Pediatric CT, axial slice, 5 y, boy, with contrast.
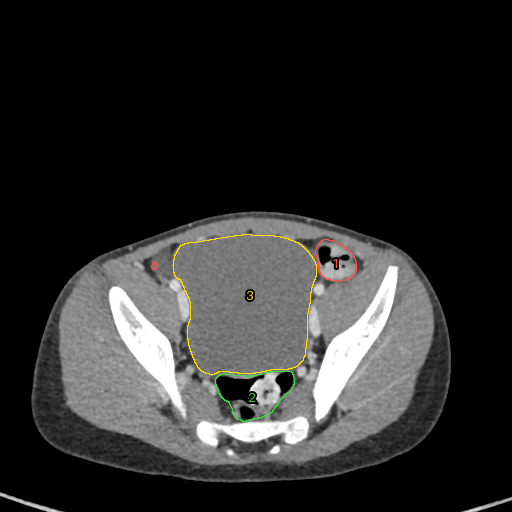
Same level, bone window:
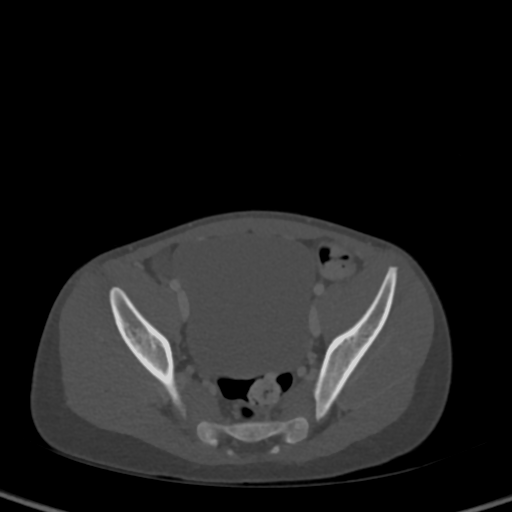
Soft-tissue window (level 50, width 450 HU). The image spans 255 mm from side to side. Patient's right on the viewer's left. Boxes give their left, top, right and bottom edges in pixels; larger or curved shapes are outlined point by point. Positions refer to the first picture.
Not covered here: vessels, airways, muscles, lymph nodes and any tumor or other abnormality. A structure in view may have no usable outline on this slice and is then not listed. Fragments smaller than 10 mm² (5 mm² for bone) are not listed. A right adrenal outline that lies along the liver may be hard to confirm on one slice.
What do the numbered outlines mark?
1: large intestine
2: rectum
3: urinary bladder
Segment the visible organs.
- Large intestine: left=151, top=262, right=156, bottom=269; left=315, top=239, right=356, bottom=281; 3.5 cm²
- Urinary bladder: outline (242, 234) (288, 238) (301, 244) (314, 259) (316, 276) (307, 314) (305, 355) (297, 366) (288, 369) (255, 373) (219, 371) (211, 375) (197, 367) (188, 345) (190, 302) (182, 283) (174, 275) (173, 259) (184, 243); 41.3 cm²
- Rectum: outline (270, 371) (291, 371) (294, 377) (291, 390) (269, 414) (246, 421) (237, 419) (233, 415) (229, 403) (218, 393) (215, 378) (223, 373) (249, 376); 7.0 cm²
- Bones: outline (114, 286) (125, 292) (139, 312) (170, 343) (174, 362) (174, 378) (185, 411) (184, 415) (163, 386) (136, 359) (122, 339) (109, 302) (109, 291); outline (299, 416) (306, 419) (308, 426) (305, 436) (294, 443) (288, 443) (285, 440) (286, 435) (284, 432) (276, 433) (258, 440) (245, 441) (234, 437) (222, 429) (217, 429) (215, 431) (217, 443) (211, 445) (202, 441) (197, 433) (197, 426) (202, 421) (223, 426) (231, 426) (248, 422) (286, 422); left=271, top=446, right=279, bottom=453; outline (389, 266) (397, 267) (397, 278) (387, 319) (327, 412) (317, 420) (313, 390) (327, 347) (337, 335) (351, 327) (362, 316) (376, 295)
- Skin surface: outline (238, 211) (279, 211) (332, 222) (389, 242) (418, 264) (443, 309) (451, 347) (447, 397) (431, 431) (404, 454) (352, 473) (303, 481) (236, 485) (192, 483) (115, 471) (73, 459) (53, 448) (34, 421) (32, 378) (48, 316) (68, 280) (82, 266) (105, 252) (193, 220)